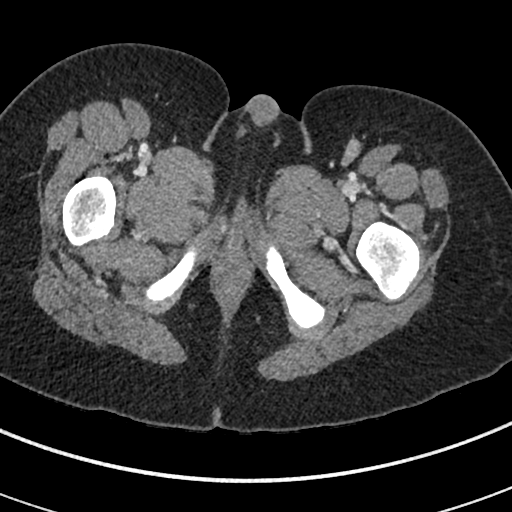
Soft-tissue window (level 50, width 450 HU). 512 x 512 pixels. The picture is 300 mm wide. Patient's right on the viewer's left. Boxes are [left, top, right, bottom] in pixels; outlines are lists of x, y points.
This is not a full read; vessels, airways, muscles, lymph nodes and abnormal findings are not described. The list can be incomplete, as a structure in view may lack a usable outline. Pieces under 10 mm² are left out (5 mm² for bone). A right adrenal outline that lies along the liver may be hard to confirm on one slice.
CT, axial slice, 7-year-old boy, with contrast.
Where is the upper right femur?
Outline 96,176 105,177 113,187 115,195 114,223 106,234 75,245 69,240 64,230 63,202 67,193 78,182.
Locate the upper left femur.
Outline 377,221 404,232 415,243 419,252 419,264 415,276 405,291 393,300 383,294 355,254 363,232.
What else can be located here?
Remaining bones: outline 189,251 193,251 195,254 193,263 187,276 179,287 171,295 163,299 155,301 150,299 147,296 147,290 158,280 167,275; outline 271,247 273,247 281,257 290,281 301,292 323,308 323,317 316,324 307,328 301,327 290,315 286,299 266,267 268,261 266,254
Body surface (skin): outline 123,42 171,48 202,60 219,74 231,99 237,104 265,96 294,113 327,88 363,84 421,96 457,116 476,135 510,181 510,365 486,379 379,419 292,433 238,433 225,429 197,432 152,427 111,413 75,409 2,381 1,109 39,74 60,60 88,48